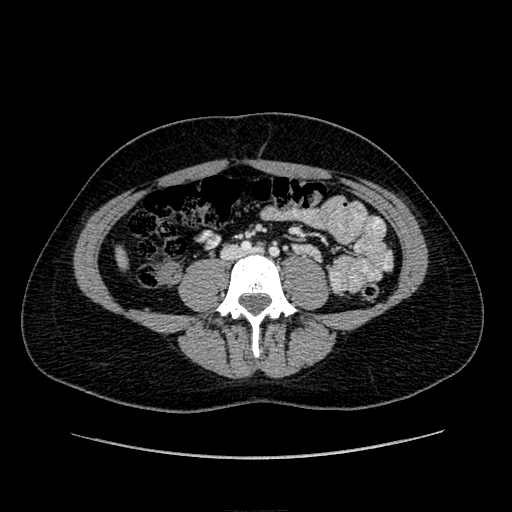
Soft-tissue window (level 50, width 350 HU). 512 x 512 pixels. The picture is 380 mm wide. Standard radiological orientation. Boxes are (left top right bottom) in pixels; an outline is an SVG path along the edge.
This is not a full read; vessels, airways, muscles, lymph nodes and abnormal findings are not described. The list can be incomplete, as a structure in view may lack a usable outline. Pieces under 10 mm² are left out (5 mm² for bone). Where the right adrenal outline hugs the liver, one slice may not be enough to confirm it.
Axial CT image, 15 y, female, with intravenous and oral contrast.
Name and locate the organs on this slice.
Liver: (114 245 129 270)
Large intestine: outline M210 174L301 176L319 182L324 188V196L312 207H250L235 222L219 229L186 227L187 247L179 281L173 285L144 287L135 272L146 260L139 254V242L127 233L126 220L153 190Z; (360 283 379 303)
Small intestine: (193 230 220 250); outline M337 195H343L349 201H359L369 214L385 220L387 226L382 238L394 253L393 270L385 271L381 281H366L357 292L346 291L342 294L332 290L327 265L338 255L352 254L351 248L340 245L328 231L299 220L264 221L260 218L264 208L313 209Z; outline M295 244L313 245L319 251L322 260L318 261L308 254L296 253L292 248V246Z
Bones: outline M250 255L262 256L273 263L277 269L283 295L295 309L288 315L281 311L276 318L268 313L262 318L258 325L259 354L257 356L254 355L252 350L253 331L247 317L240 313L234 318L230 311L222 315L218 309L228 292L234 266L239 260Z with a hole M258 291L268 294L272 301L260 314L253 316L237 300L238 296L243 293Z
Skin surface: outline M261 112L300 114L347 128L386 152L420 187L458 239L479 284L483 327L470 360L452 376L409 399L360 411L247 403L199 413H154L102 401L47 377L33 363L24 345L20 321L22 302L38 256L91 175L121 146L159 126L190 118Z